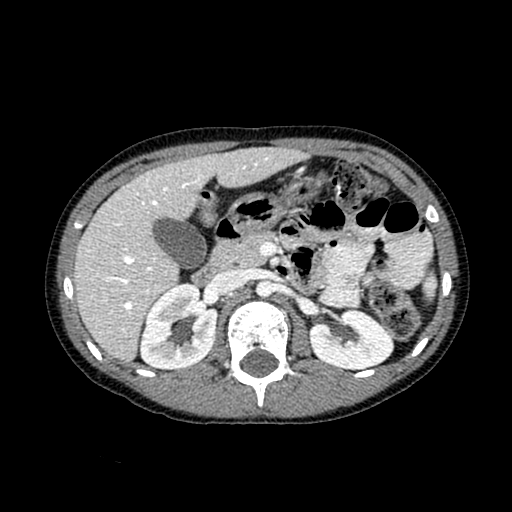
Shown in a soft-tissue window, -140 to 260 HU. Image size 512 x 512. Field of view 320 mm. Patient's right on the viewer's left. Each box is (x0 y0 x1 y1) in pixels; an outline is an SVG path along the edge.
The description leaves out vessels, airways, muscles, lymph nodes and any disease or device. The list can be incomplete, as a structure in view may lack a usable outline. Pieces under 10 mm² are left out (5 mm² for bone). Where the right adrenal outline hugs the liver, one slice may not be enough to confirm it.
Axial CT image, 11-year-old boy, IV and oral contrast given.
On this slice:
The liver is at outline M252 148L295 149L309 156L255 182L236 187L222 185L213 175L201 187V197L187 216L163 215L154 219L150 226L151 237L177 267L178 281L160 293L149 306L139 328L133 358L123 360L109 354L95 340L81 317L75 284L76 250L96 212L120 188L153 168Z; 67.3 cm². The right kidney is at outline M184 284L196 287L198 304L202 310L213 308L216 311L212 343L206 354L192 364L171 369L156 367L145 361L141 352L142 334L148 314L162 295Z; 18.6 cm². Gallbladder: (152 219 205 268); 7.4 cm². Duodenum at outline M223 216H226L229 219L239 235L238 240L233 246L232 259L234 265L231 268H225L217 271L203 287H198L192 281V275L201 270L208 261L216 242L214 227Z; 5.7 cm². Large intestine: (198 188 218 227); (331 158 373 213); (367 279 420 341); 18.0 cm². The stomach is at outline M295 178H311L317 181L320 186V192L307 201H297L291 204L269 227L250 235H242L229 217L231 205L244 195L255 192L279 196Z; 10.2 cm². Pancreas: outline M266 231H272L275 236L270 240H264L260 243L258 247L259 253L266 258L265 262L247 267H242L238 265L235 261L236 244L243 238L255 236Z; 3.5 cm². Spinal canal at (243 352 276 377). Small intestine at outline M378 195H386L395 202L407 200L415 203L431 232L432 257L418 286L408 290L389 279L374 278L361 289L357 307H338L319 300L318 290L309 295L302 294L276 271L282 258L288 254L279 238V227L285 218L326 198L344 212L354 215Z; 49.4 cm². The left kidney is at outline M345 309H356L366 313L385 330L392 341L393 348L384 360L362 368H343L325 362L316 355L310 341V331L316 324L326 326L331 335L339 342H347L352 337L351 330L341 316Z; 12.6 cm². The spleen is at (422 269 436 303); 1.5 cm². Bones at (64 277 72 298); (87 341 101 360); (137 369 154 376); outline M250 302H265L284 315L283 320L287 325L285 361L293 372L292 374L286 372L281 379L272 381L265 387L261 405L258 404L254 388L232 375V354L228 339L230 318L238 308Z with a hole M255 347L268 350L280 362L275 370L262 378L247 374L238 365L243 356Z; (355 370 373 377); (412 338 427 356); (425 206 438 221); (442 272 451 295). The skin surface is at outline M311 124L354 128L389 142L427 173L450 204L467 254L469 294L461 324L442 357L412 385L369 409L340 419L298 425L187 423L143 409L91 380L69 357L56 336L44 293L52 236L74 193L113 156L152 136L207 126L256 128Z.